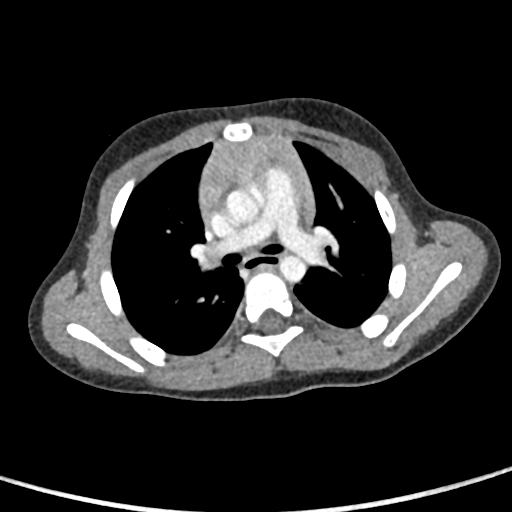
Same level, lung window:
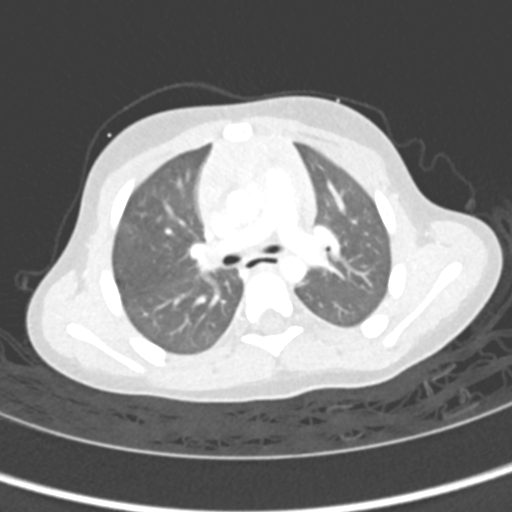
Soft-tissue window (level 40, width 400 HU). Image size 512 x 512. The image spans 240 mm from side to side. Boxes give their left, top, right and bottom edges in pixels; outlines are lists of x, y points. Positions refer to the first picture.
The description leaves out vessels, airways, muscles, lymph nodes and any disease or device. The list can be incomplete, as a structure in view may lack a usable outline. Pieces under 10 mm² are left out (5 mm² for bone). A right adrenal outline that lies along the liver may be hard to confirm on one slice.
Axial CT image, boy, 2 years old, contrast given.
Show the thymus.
Outline (256, 135) (284, 138) (293, 146) (314, 197) (315, 210) (311, 225) (306, 224) (300, 211) (292, 174) (276, 160) (265, 161) (248, 183) (234, 181) (212, 207) (204, 222) (199, 203) (200, 181) (214, 144) (218, 140) (242, 142).
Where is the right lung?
Outline (207, 144) (211, 148) (196, 185) (203, 235) (201, 240) (191, 245) (189, 254) (202, 273) (218, 268) (225, 256) (237, 255) (239, 260) (235, 267) (243, 283) (243, 292) (229, 325) (209, 348) (192, 354) (177, 354) (147, 339) (129, 320) (114, 279) (112, 247) (126, 204) (136, 187) (169, 159).
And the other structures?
Esophagus: left=243, top=255, right=279, bottom=270
Spinal canal: outline (269, 309) (279, 313) (284, 320) (283, 328) (279, 332) (274, 334) (265, 333) (261, 331) (258, 327) (258, 323) (262, 314)
Left lung: outline (297, 144) (318, 152) (363, 189) (373, 201) (389, 239) (391, 264) (385, 294) (377, 306) (354, 325) (327, 321) (309, 309) (294, 290) (305, 283) (304, 278) (312, 268) (332, 272) (342, 278) (334, 263) (344, 260) (335, 233) (328, 226) (316, 222) (316, 193) with a hole (328, 181) (342, 195) (343, 212) (335, 204) (327, 187)
Bones: outline (71, 323) (78, 324) (84, 327) (110, 349) (134, 361) (143, 370) (136, 371) (92, 343) (74, 337) (67, 330) (68, 325); outline (105, 271) (108, 271) (110, 273) (119, 296) (120, 312) (117, 315) (113, 313) (108, 307) (101, 290) (100, 280) (102, 274); outline (129, 181) (133, 182) (132, 188) (127, 197) (121, 214) (116, 224) (113, 226) (110, 219) (114, 200) (119, 191); outline (132, 338) (141, 338) (161, 349) (164, 353) (164, 357) (162, 359) (163, 365) (153, 364) (141, 356) (131, 344) (130, 341); left=224, top=123, right=251, bottom=141; outline (294, 326) (300, 327) (302, 330) (297, 335) (294, 336) (279, 351) (277, 355) (274, 355) (266, 349) (257, 345) (242, 340) (242, 338) (247, 335) (264, 337) (282, 334) (289, 328); outline (263, 273) (270, 273) (280, 279) (285, 286) (288, 296) (287, 299) (290, 302) (292, 309) (291, 313) (286, 316) (272, 307) (267, 307) (258, 318) (252, 322) (246, 315) (247, 286) (252, 278); left=362, top=315, right=387, bottom=337; outline (377, 191) (385, 197) (394, 214) (395, 228) (392, 232) (389, 231) (378, 209) (375, 200) (375, 193); outline (454, 262) (457, 262) (461, 265) (459, 273) (434, 296) (428, 304) (400, 332) (395, 341) (391, 345) (385, 345) (384, 340) (386, 337) (416, 309) (431, 291) (443, 270); left=389, top=264, right=406, bottom=297
Skin surface: outline (276, 98) (325, 100) (362, 116) (389, 141) (414, 184) (428, 200) (480, 222) (493, 235) (499, 250) (499, 272) (489, 296) (471, 320) (444, 345) (381, 381) (355, 387) (325, 387) (271, 399) (192, 401) (122, 393) (89, 385) (51, 365) (40, 354) (30, 335) (30, 306) (36, 291) (72, 237) (88, 179) (102, 153) (125, 130) (158, 114)